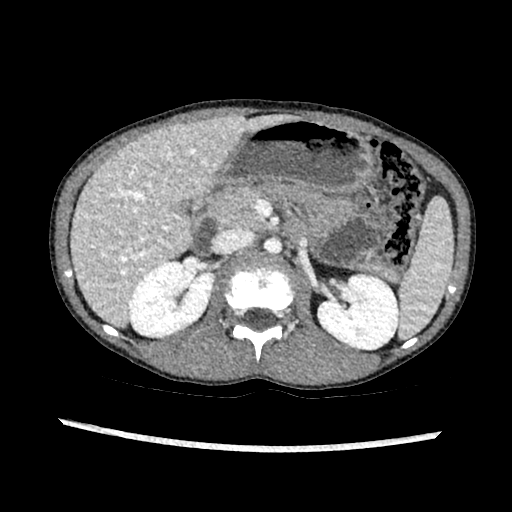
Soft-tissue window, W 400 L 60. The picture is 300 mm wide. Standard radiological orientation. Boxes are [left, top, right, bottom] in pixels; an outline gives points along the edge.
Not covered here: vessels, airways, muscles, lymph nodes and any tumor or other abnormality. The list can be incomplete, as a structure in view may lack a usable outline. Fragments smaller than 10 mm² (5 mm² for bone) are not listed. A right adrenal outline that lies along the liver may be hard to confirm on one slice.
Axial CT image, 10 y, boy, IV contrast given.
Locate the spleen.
Outline 435,195 446,201 452,224 453,254 450,272 441,299 429,320 412,336 400,339 398,289 412,259 426,208.
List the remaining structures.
- Liver: outline 274,114 299,117 268,123 241,136 206,187 198,195 175,203 176,209 189,218 189,244 186,249 150,269 137,282 129,297 124,327 112,325 100,317 80,288 71,253 74,214 82,190 93,173 117,151 160,128 231,116 252,118
- Right kidney: outline 172,261 179,262 185,267 185,275 177,288 176,304 181,302 200,273 210,272 213,274 213,280 207,304 195,321 171,333 159,337 138,333 133,328 129,315 132,295 146,275 158,266
- Gallbladder: [177, 201, 185, 208]
- Duodenum: outline 214,179 217,179 227,185 227,187 216,194 210,202 211,211 220,221 221,227 213,239 211,253 209,255 201,255 195,253 190,244 192,209 197,199; outline 291,219 298,220 303,226 302,235 297,241 291,240 282,231 283,225
- Pancreas: outline 233,185 249,186 255,188 260,193 254,206 267,223 265,231 258,232 245,228 228,227 223,224 213,211 212,201 214,198; outline 374,262 385,264 396,270 400,275 399,282 396,283 390,281 378,275 366,271 361,271 355,267 357,263 368,264
- Stomach: outline 296,119 335,126 359,135 371,154 371,175 366,184 356,191 335,193 286,179 225,182 220,178 220,171 229,156 247,136 270,124
- Spinal canal: outline 252,308 265,308 269,310 274,316 274,323 269,328 261,331 256,331 247,327 242,321 243,315 246,311
- Small intestine: outline 267,181 300,185 330,195 353,196 360,193 374,203 386,204 391,221 378,250 361,257 349,267 318,259 312,253 305,225 300,219 302,208 294,202 290,203 285,219 280,209 260,191 260,186
- Left kidney: outline 358,274 379,278 390,288 397,301 396,327 391,336 374,349 355,347 341,341 327,331 317,318 318,306 323,302 335,302 346,310 356,300 349,289 348,280
- Large intestine: outline 374,137 396,143 416,165 425,181 423,196 414,216 414,245 401,272 387,261 383,249 383,243 394,219 393,201 390,198 390,186 380,177 376,156 368,143 368,140
- Bones: [103, 325, 117, 335]; outline 262,268 266,271 280,272 288,279 287,283 292,292 291,301 277,312 268,307 252,306 242,314 237,314 228,303 225,295 231,292 230,282 232,278 239,271 254,272; outline 237,325 245,326 255,332 262,332 278,325 281,327 282,336 280,338 273,337 265,341 261,347 259,358 257,359 253,343 248,338 237,338 233,335 233,330; [402, 338, 416, 348]
- Skin surface: outline 231,98 311,102 361,112 427,144 454,168 473,205 473,270 456,316 424,350 374,379 339,389 293,389 261,380 217,386 195,385 167,379 133,363 100,343 75,319 56,285 48,240 54,196 67,171 94,143 124,126 187,104